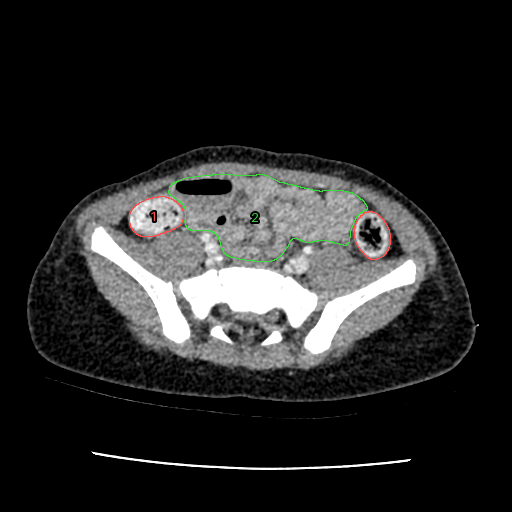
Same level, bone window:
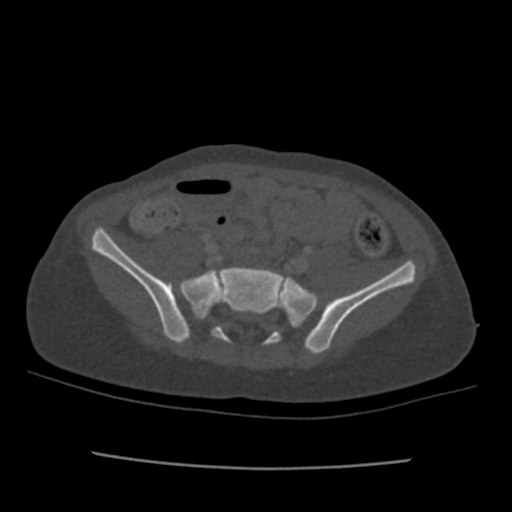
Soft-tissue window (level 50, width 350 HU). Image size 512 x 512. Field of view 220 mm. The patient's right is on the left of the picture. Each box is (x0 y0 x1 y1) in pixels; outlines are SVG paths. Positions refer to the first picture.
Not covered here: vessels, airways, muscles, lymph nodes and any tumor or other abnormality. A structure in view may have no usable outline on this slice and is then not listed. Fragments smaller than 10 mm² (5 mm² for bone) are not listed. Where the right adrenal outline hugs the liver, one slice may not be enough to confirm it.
Axial CT, 3-year-old male, with intravenous contrast.
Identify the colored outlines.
1: large intestine
2: small intestine
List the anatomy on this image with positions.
The small intestine is at outline M212 174H264L280 182L313 190L348 191L362 199L367 209L356 217L346 245L293 238L283 253L271 261L230 257L223 252L213 232L186 227L183 205L168 193L169 186L178 180Z; about 21.4 cm² on this slice. Large intestine at (129 196 183 236); (354 211 390 259); about 5.8 cm² on this slice. Skeleton: outline M99 227L103 228L114 242L145 270L166 283H171L177 306L189 328V336L182 342L178 343L164 334L158 311L143 286L116 263L91 248L92 234Z; outline M229 267L267 269L285 278L288 276L315 294L316 306L296 327L290 323L282 307H273L263 313L235 311L226 302L220 301L214 303L203 318L197 317L182 294L180 283L211 269L219 271Z; (211 325 230 342); (263 330 281 345); outline M408 260H411L415 265V278L411 283L383 291L352 310L339 325L327 349L319 353H312L304 346L307 335L318 322L328 302L367 286Z. Outer skin contour: outline M215 145L252 146L347 162L382 178L416 204L447 243L469 296L474 333L460 361L433 379L393 391L339 401L287 403L191 398L130 389L72 373L43 357L28 327V291L42 256L69 212L87 195L104 186L184 152Z.